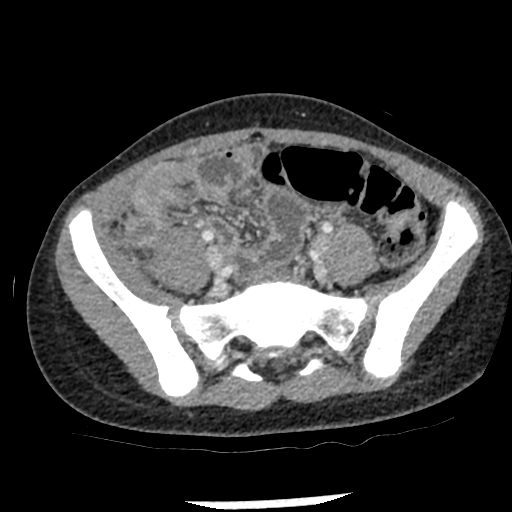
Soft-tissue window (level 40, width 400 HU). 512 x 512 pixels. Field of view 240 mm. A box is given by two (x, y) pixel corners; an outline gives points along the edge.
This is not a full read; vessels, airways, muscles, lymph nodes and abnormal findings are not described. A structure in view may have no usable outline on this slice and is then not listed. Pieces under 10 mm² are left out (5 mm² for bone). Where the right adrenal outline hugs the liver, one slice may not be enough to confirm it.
CT, axial slice, 7 y, girl, contrast-enhanced.
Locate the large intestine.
At (121, 214)-(159, 249); outline (286, 144) (357, 148) (370, 162) (382, 164) (415, 188) (424, 201) (428, 217) (423, 254) (395, 269) (384, 267) (379, 261) (370, 230) (353, 211) (305, 198) (290, 186) (276, 186) (264, 181) (258, 167) (260, 159) (267, 151).
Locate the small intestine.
Outline (251, 142) (261, 142) (268, 148) (257, 161) (259, 178) (310, 204) (314, 217) (298, 253) (287, 265) (238, 282) (231, 261) (213, 233) (200, 224) (200, 218) (205, 213) (215, 214) (253, 244) (259, 244) (267, 237) (268, 229) (263, 224) (237, 204) (217, 204) (197, 198) (185, 200) (170, 220) (161, 222) (154, 215) (135, 210) (130, 193) (139, 176) (159, 162) (194, 157).
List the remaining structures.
Skeleton: outline (83, 210) (91, 215) (95, 238) (116, 277) (141, 300) (167, 306) (166, 317) (197, 373) (196, 385) (187, 393) (173, 396) (165, 392) (153, 356) (143, 338) (121, 308) (81, 266) (73, 247) (69, 224); outline (275, 282) (298, 284) (329, 296) (362, 299) (367, 308) (347, 347) (341, 351) (334, 349) (312, 329) (306, 330) (290, 347) (262, 347) (247, 336) (238, 334) (223, 345) (215, 359) (211, 359) (186, 333) (180, 321) (183, 306) (219, 303) (251, 286); (217, 357)-(223, 363); (233, 364)-(261, 381); (300, 359)-(321, 375); outline (451, 201) (469, 214) (477, 237) (442, 275) (417, 309) (402, 342) (401, 363) (397, 370) (386, 377) (377, 377) (365, 368) (364, 357) (375, 331) (379, 305) (384, 298) (408, 284) (429, 260) (442, 231) (446, 206)
Outer skin contour: outline (256, 93) (304, 95) (341, 106) (452, 166) (483, 192) (510, 229) (511, 240) (510, 301) (487, 362) (471, 384) (440, 403) (402, 417) (341, 429) (246, 438) (182, 437) (119, 429) (82, 415) (62, 400) (44, 378) (27, 331) (28, 281) (54, 214) (83, 180) (160, 124) (209, 102)